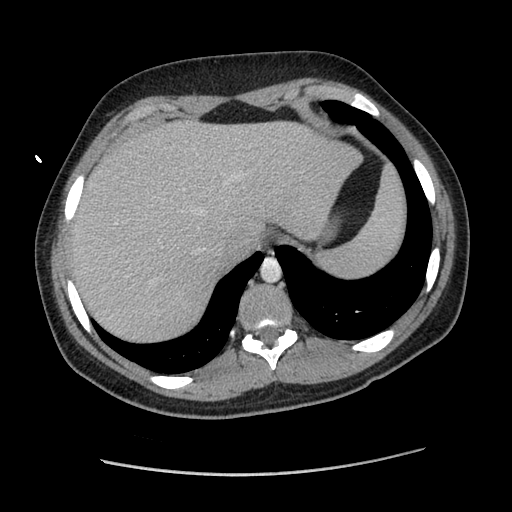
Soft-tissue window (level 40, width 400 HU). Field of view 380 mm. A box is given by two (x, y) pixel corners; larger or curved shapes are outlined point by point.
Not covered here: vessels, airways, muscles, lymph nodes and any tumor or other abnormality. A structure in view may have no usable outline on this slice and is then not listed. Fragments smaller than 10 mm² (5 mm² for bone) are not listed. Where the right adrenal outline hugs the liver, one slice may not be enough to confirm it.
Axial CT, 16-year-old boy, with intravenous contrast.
On this slice:
| Structure | Location |
|---|---|
| Liver | outline (178, 119) (218, 125) (293, 122) (345, 143) (361, 158) (339, 186) (325, 215) (322, 230) (315, 239) (305, 239) (279, 226) (271, 228) (253, 250) (217, 278) (205, 310) (192, 328) (164, 339) (132, 341) (106, 328) (84, 303) (72, 267) (75, 217) (86, 182) (106, 148) (130, 134) |
| Right lung | outline (256, 253) (259, 255) (259, 265) (239, 296) (235, 319) (225, 342) (208, 361) (198, 367) (178, 373) (155, 371) (119, 353) (97, 331) (100, 328) (129, 344) (159, 344) (185, 336) (203, 318) (217, 284) |
| Spinal canal | outline (265, 327) (272, 327) (277, 332) (276, 338) (270, 343) (263, 341) (260, 336) (261, 330) |
| Esophagus | outline (272, 234) (282, 235) (282, 240) (277, 242) (274, 247) (268, 249) (264, 247) (263, 242) (267, 236) (270, 236) |
| Left lung | outline (327, 100) (342, 102) (365, 112) (391, 134) (403, 149) (419, 182) (431, 220) (429, 255) (417, 296) (386, 327) (357, 339) (331, 337) (310, 323) (292, 302) (276, 256) (279, 246) (290, 246) (319, 272) (352, 282) (369, 278) (386, 267) (404, 243) (408, 199) (400, 172) (354, 123) (332, 118) (322, 106) |
| Spleen | outline (388, 163) (391, 163) (397, 173) (405, 200) (405, 224) (397, 248) (384, 264) (367, 275) (344, 278) (328, 272) (318, 263) (317, 254) (347, 244) (364, 228) (374, 211) (382, 173) |
| Stomach | outline (333, 217) (335, 218) (337, 224) (337, 231) (328, 242) (323, 245) (320, 245) (319, 240) (329, 221) |
| Bones | outline (80, 176) (83, 180) (82, 191) (73, 215) (68, 218) (65, 213) (66, 200) (71, 187); outline (69, 282) (75, 288) (88, 318) (88, 330) (80, 322) (72, 307) (68, 295); outline (156, 376) (188, 377) (191, 378) (191, 381) (181, 387) (170, 389) (162, 387) (155, 383) (152, 380) (152, 378); outline (286, 330) (294, 331) (297, 337) (295, 341) (284, 349) (278, 356) (275, 363) (275, 367) (273, 369) (270, 367) (269, 363) (264, 357) (258, 353) (246, 350) (242, 344) (242, 340) (249, 334) (254, 340) (258, 340) (262, 343) (262, 349) (270, 350) (278, 344) (278, 338) (282, 336) (286, 332); (261, 319)-(272, 325); outline (356, 94) (359, 94) (368, 100) (376, 108) (378, 112) (377, 114) (375, 115) (353, 105) (352, 103) (355, 100); outline (386, 331) (392, 332) (392, 336) (390, 340) (381, 349) (374, 352) (366, 352) (358, 349) (356, 350) (353, 348) (356, 344); outline (416, 160) (425, 168) (431, 179) (434, 189) (433, 202) (427, 197) (416, 173) (414, 166) (414, 162); outline (436, 249) (439, 254) (439, 263) (435, 279) (431, 287) (428, 289) (426, 273) (430, 256) (432, 252) |
| Skin surface | outline (287, 50) (326, 52) (363, 69) (425, 128) (447, 157) (463, 193) (469, 225) (467, 279) (457, 319) (443, 338) (404, 365) (358, 391) (330, 401) (229, 419) (174, 417) (126, 403) (82, 377) (68, 364) (46, 317) (36, 276) (34, 245) (40, 216) (54, 181) (94, 107) (110, 89) (126, 78) (155, 66) (189, 58) |